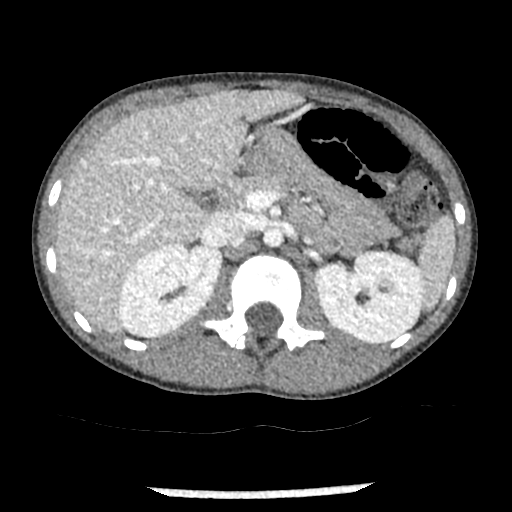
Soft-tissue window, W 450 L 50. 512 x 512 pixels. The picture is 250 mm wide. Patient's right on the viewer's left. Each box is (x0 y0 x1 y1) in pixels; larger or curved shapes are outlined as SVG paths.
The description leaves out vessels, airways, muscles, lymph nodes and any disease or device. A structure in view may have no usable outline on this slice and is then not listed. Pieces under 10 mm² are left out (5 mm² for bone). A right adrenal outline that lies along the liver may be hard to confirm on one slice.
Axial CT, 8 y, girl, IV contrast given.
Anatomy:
- Liver: outline M274 90L296 93L304 101L258 118L248 126L241 150L231 168V177L219 187L202 190L196 198L197 207L209 216L199 235L191 241L163 243L139 255L126 269L119 286L116 317L120 329L106 333L96 327L76 305L66 287L57 247L60 201L84 154L113 124L130 114L215 92Z
- Right kidney: outline M167 244H180L187 250L197 245L217 249L222 256L219 277L207 302L187 322L164 335L140 337L127 331L120 320L119 299L124 279L139 258Z
- Gallbladder: (198 190 219 211)
- Pancreas: outline M264 175H273L280 178L285 184V190L280 192H275L270 189L253 190L246 194L244 202H233L230 193V188L233 184L246 178Z
- Duodenum: outline M249 150L264 152L270 156L272 159V167L269 172L253 174L246 177H238L233 174L234 168L238 160L245 152Z
- Vertebral canal: outline M261 302H268L273 304L282 315L280 325L273 331H258L252 328L244 317L245 312L252 305Z
- Small bowel: outline M333 104L373 116L404 140L413 152V161L401 177L383 180L388 193L394 195L392 215L403 227V234L365 247L352 259L339 253L327 257L312 249L315 241L306 233L300 235L284 218L280 202L288 195L287 184L273 173L275 159L266 151L253 147L256 141L253 128L271 124L293 135L298 120L306 111Z with a hole M302 190L319 199L328 216L325 220L309 206L297 202Z
- Left kidney: outline M366 250L389 251L406 257L417 269L421 281V304L414 323L401 335L382 343L360 341L332 324L325 317L316 293L314 277L320 268L334 261L350 265L359 253Z
- Large bowel: outline M410 170L423 171L432 178L439 190L446 212L429 226L423 236L419 251L414 255L401 253L393 246V243L407 232V227L396 218L394 208L400 186Z
- Spleen: outline M446 215L452 218L454 225L455 245L453 262L439 302L431 311L425 313L422 311L423 282L419 264L420 252L430 228Z
- Bone: (46 248 56 272); (48 180 61 205); (74 311 91 331); (124 339 146 350); outline M259 255L282 259L295 270L301 294L296 321L304 329L323 332L321 339L308 340L302 346L297 345L290 350L285 340L277 336L283 315L268 300L255 302L244 312L248 330L243 334L244 347L241 349L232 347L216 330L204 325L208 320L226 319L232 314L234 309H228L232 300V280L248 259Z; (391 333 410 347); (446 277 456 299); (454 203 465 223)
- Body surface (skin): outline M211 72L309 74L363 88L417 117L457 164L473 203L477 226L475 267L467 295L454 319L430 346L378 383L355 393L326 399H292L261 393L205 395L170 391L124 375L90 356L66 334L46 305L34 269L32 221L40 186L64 140L94 106L124 88L158 78Z